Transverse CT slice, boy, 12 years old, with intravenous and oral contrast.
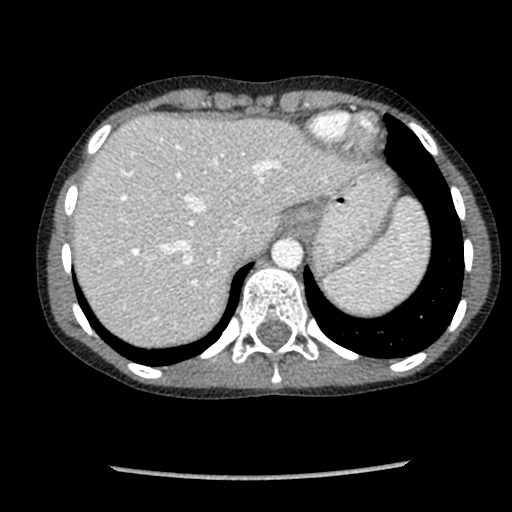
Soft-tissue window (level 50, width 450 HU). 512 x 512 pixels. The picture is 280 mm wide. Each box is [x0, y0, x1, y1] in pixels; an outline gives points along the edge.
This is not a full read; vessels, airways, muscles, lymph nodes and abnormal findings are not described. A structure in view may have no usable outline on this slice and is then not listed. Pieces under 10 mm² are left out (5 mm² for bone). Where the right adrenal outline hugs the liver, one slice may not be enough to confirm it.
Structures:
Liver: outline 145,116 204,121 280,120 292,124 309,144 326,154 347,161 374,162 333,189 281,210 277,228 268,244 260,252 233,266 227,281 223,310 206,333 177,345 140,346 112,332 94,311 75,268 72,236 78,197 99,151 119,128
Right lung: outline 244,267 248,269 239,288 237,303 219,336 202,351 173,363 148,365 134,361 121,354 103,339 92,326 81,305 81,295 99,324 111,335 134,348 147,351 186,346 204,338 220,322 228,306 234,277
Spinal canal: [259, 321, 289, 347]
Esophagus: [284, 205, 316, 223]
Heart: outline 336,108 355,108 368,112 377,118 382,128 382,140 373,153 364,158 340,156 317,147 306,138 303,133 306,121 314,114
Left lung: outline 387,115 398,120 417,138 449,190 461,233 463,273 453,314 433,341 413,353 378,357 345,347 322,330 308,303 304,278 308,271 322,296 336,310 359,320 387,316 422,284 432,259 432,225 415,190 388,160
Stomach: outline 372,169 388,170 397,180 397,194 384,226 360,252 328,273 318,274 311,261 311,245 321,207 344,184
Spleen: outline 404,195 412,197 420,205 427,220 429,254 425,269 412,291 391,309 374,316 350,313 328,296 322,282 382,237 390,223 394,205
Bones: [61, 244, 71, 272]; [65, 186, 78, 215]; [73, 304, 92, 334]; [88, 125, 110, 153]; [128, 363, 161, 378]; outline 267,268 287,273 294,278 306,313 304,327 306,329 310,321 314,320 329,340 355,353 355,359 339,355 308,333 306,336 313,340 318,352 315,359 308,359 294,349 280,352 279,349 290,338 292,329 278,316 265,318 256,327 256,336 271,350 269,353 254,351 242,362 234,361 233,349 239,337 236,336 215,355 201,357 220,338 233,318 242,327 240,311 246,284 255,273; [272, 368, 280, 382]; outline 419,353 425,354 425,357 417,365 403,371 395,371 391,368 393,364 403,361; outline 411,123 423,129 433,140 437,150 435,154 431,153 424,146 420,138 410,126; [450, 300, 466, 330]; [451, 187, 464, 218]; [464, 240, 473, 270]
Skin surface: outline 190,75 250,81 306,75 364,80 403,97 437,129 466,162 483,190 495,221 501,260 493,306 477,334 453,360 420,381 354,395 186,399 157,395 125,385 87,365 62,345 46,322 36,278 38,227 54,177 81,134 113,99 146,82